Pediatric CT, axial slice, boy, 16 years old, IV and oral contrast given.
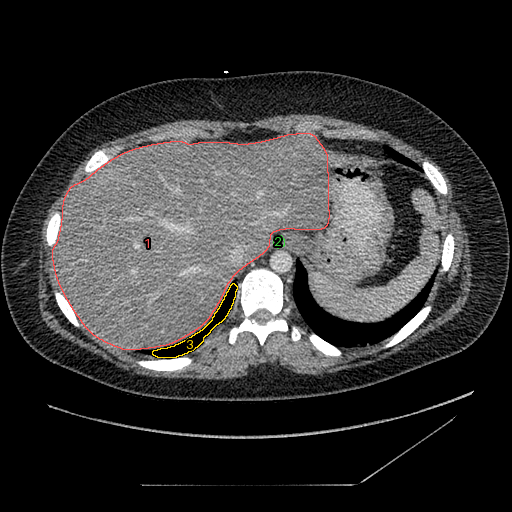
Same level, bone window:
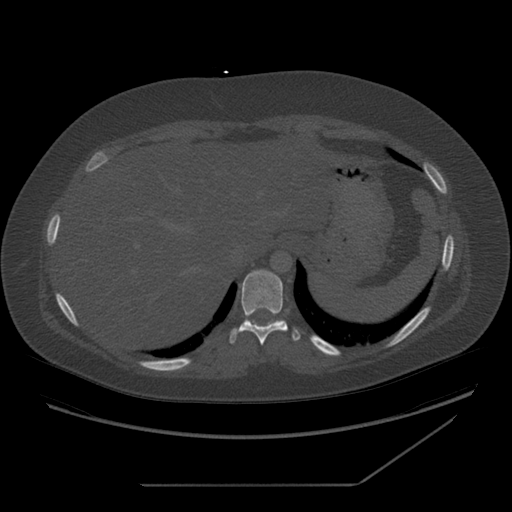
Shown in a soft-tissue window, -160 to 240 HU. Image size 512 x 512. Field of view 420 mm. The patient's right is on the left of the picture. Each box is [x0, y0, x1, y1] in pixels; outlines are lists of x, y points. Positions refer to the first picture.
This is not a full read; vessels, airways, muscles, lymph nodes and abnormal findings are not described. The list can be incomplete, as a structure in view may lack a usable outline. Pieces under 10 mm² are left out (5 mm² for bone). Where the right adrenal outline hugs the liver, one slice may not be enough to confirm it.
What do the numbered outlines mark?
1: liver
2: esophagus
3: right lung
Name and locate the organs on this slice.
Spinal canal at outline 260,309 266,309 270,314 269,320 265,323 260,323 255,318 256,312. Right lung: outline 232,283 237,286 237,289 231,308 225,318 203,338 203,341 197,347 187,353 176,357 157,357 152,354 153,350 173,346 201,330 212,319 214,313 219,307. Left lung at outline 298,262 305,269 307,289 315,303 331,316 347,322 360,324 384,322 405,308 427,286 429,290 419,310 390,335 375,343 366,342 363,345 357,343 350,346 335,345 322,338 306,322 296,304 294,280; outline 389,149 405,157 411,163 406,164 398,161 390,155 388,152. Esophagus at [273, 235, 284, 248]. Liver: outline 296,133 314,135 327,154 329,218 324,228 274,231 267,249 232,277 209,318 172,343 122,349 99,339 84,326 58,283 52,260 52,249 61,225 63,200 71,186 118,155 142,146 170,141 247,144. Spleen at outline 415,188 422,188 433,199 440,226 439,254 423,286 406,304 382,319 347,320 327,311 310,291 309,277 312,273 321,274 349,287 374,288 396,276 415,258 422,228 421,216 410,197 410,191. The stomach is at outline 347,158 363,159 373,165 392,209 389,242 383,261 374,273 356,283 333,277 315,267 310,260 317,238 332,220 332,164. Bones at outline 56,214 59,216 60,220 59,227 54,242 50,244 47,240 46,233 50,220; outline 57,294 60,294 65,299 75,316 77,324 71,322 62,311 56,300; outline 97,152 102,152 107,157 107,160 95,169 88,171 86,167 90,159; outline 176,358 186,358 189,360 189,363 180,369 171,371 150,369 141,364 141,362 155,360 171,360; outline 246,319 261,326 271,321 283,320 286,323 287,328 284,331 274,330 270,332 262,343 259,341 257,336 253,332 247,330 238,332 236,334 235,340 232,343 230,342 230,332 234,328 237,328; outline 254,270 266,270 272,272 281,281 282,303 278,312 272,313 268,309 261,307 249,315 244,313 241,301 242,283 246,276; [292, 330, 299, 340]; outline 312,336 317,336 330,344 336,348 339,353 337,355 325,354 312,343 310,339; outline 424,308 428,308 429,310 421,323 403,339 397,343 389,345 389,343 400,330; outline 425,163 433,166 443,178 446,186 446,191 444,193 441,192 433,184 426,174 424,169; outline 448,236 451,236 453,239 453,254 451,262 446,269 442,264 442,252 444,242. Skin surface: outline 293,70 342,74 401,92 447,123 483,163 497,189 509,228 510,272 497,310 481,335 455,355 373,385 327,397 269,403 207,403 139,397 67,371 37,353 20,334 10,314 1,286 0,247 22,188 58,137 101,102 147,84 178,78 223,78.